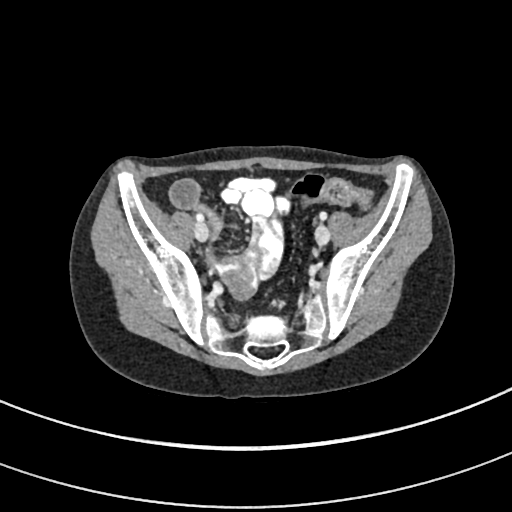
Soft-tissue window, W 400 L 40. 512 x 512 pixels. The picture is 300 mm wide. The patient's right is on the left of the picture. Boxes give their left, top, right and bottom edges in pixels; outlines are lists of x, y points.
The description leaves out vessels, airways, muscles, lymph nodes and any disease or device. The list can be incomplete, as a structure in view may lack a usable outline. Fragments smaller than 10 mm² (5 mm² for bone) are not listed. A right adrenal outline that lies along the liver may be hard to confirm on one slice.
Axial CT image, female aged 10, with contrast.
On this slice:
| Label | Position |
|---|---|
| Small intestine | outline (242, 176) (272, 178) (277, 184) (272, 193) (284, 196) (290, 203) (290, 210) (282, 220) (283, 253) (277, 270) (271, 278) (258, 284) (249, 299) (240, 301) (230, 294) (207, 264) (205, 248) (210, 234) (207, 217) (199, 211) (173, 206) (168, 190) (181, 178) (191, 178) (201, 186) (200, 200) (216, 211) (223, 221) (220, 236) (214, 244) (216, 254) (223, 257) (242, 252) (250, 239) (250, 218) (238, 204) (224, 204) (220, 198) (220, 192) (229, 181) |
| Large intestine | left=289, top=173, right=374, bottom=211 |
| Skeleton | outline (122, 172) (132, 175) (143, 208) (156, 229) (187, 256) (195, 270) (201, 295) (202, 315) (199, 332) (202, 344) (191, 338) (184, 329) (130, 229) (119, 189) (118, 175); outline (322, 316) (325, 318) (325, 325) (320, 334) (321, 337) (314, 343) (314, 347) (308, 351) (294, 354) (275, 367) (259, 369) (237, 356) (217, 353) (208, 343) (210, 339) (206, 329) (208, 317) (215, 320) (222, 332) (238, 333) (252, 319) (274, 317) (281, 320) (284, 326) (304, 333) (306, 325) (310, 321) with a hole (279, 343) (286, 346) (284, 351) (270, 360) (260, 360) (246, 350) (252, 344) (261, 346); outline (400, 164) (405, 164) (412, 170) (402, 214) (390, 238) (367, 271) (344, 326) (331, 339) (328, 336) (330, 318) (326, 286) (332, 260) (340, 250) (360, 242) (377, 224) (389, 201) (396, 167) |
| Outer skin contour | outline (278, 144) (308, 146) (372, 159) (405, 156) (425, 171) (447, 215) (455, 258) (451, 299) (431, 342) (416, 359) (382, 379) (305, 397) (189, 397) (139, 385) (113, 371) (95, 354) (82, 332) (72, 301) (68, 270) (76, 222) (100, 177) (109, 166) (128, 156) (154, 158) (220, 146) (271, 147) |